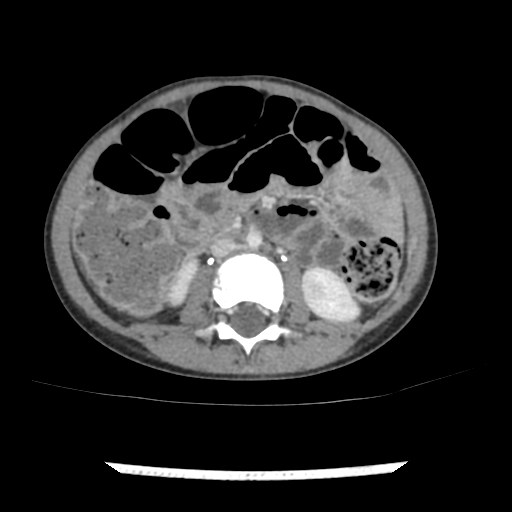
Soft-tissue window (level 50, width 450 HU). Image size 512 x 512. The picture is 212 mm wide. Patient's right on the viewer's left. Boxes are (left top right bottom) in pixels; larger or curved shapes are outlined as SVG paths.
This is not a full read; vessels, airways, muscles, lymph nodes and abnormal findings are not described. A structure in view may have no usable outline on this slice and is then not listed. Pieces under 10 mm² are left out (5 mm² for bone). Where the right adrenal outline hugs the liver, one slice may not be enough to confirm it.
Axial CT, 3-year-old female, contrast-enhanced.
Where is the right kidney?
Outline M191 259H198L199 265L191 280L187 295L181 304L178 306H172L167 302L168 289L184 264Z.
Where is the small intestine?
Outline M270 92L287 94L330 112L366 144L386 169L399 196L405 220L404 241L386 232L353 237L342 246L337 265L332 269L323 265H299L289 251L268 240L255 225L246 222L241 213L235 216L226 231L195 255L172 235L169 222L153 213L165 184L177 177L184 166L201 152L233 144L249 133L260 122L266 95Z.
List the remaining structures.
Large intestine: outline M221 85L258 89L264 101L259 118L236 140L198 150L175 175L164 176L166 180L149 212L167 223L170 236L187 254L165 290L166 307L163 311L145 319L122 313L108 305L91 286L72 245L76 207L94 161L105 147L120 142L121 129L141 112L164 105L185 109L198 92Z; outline M380 235L391 236L401 245L403 263L394 291L380 302L367 304L356 296L342 276L339 271V263L344 248L349 242Z
Left kidney: (302 267 359 320)
Bones: outline M220 322H223L228 325L236 333L244 338L254 337L273 324L277 325L280 328L286 329L288 332L281 333L275 339H263L257 341L247 352L237 340L233 338L222 339L219 336L218 331L213 327L211 328L212 326Z; outline M242 254L262 256L272 262L279 271L283 284V299L276 311L254 301H240L231 307L222 308L215 300L213 289L219 268L229 258Z
Skin surface: outline M250 76L278 77L323 92L382 128L399 143L419 171L435 215L437 256L431 284L416 312L394 336L367 355L329 371L292 379L227 381L187 377L148 367L120 355L91 336L60 300L50 278L44 251L45 223L52 197L66 169L86 144L148 95L189 79Z